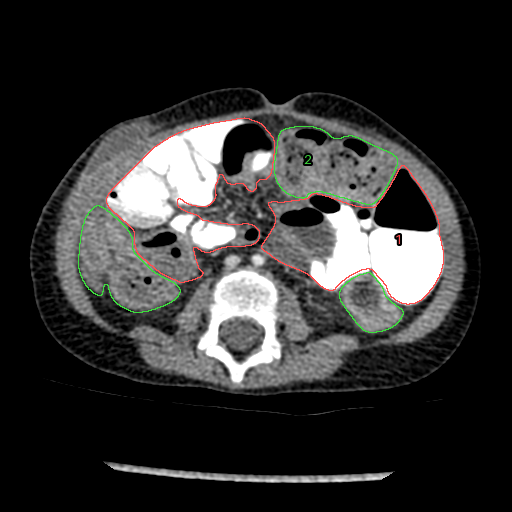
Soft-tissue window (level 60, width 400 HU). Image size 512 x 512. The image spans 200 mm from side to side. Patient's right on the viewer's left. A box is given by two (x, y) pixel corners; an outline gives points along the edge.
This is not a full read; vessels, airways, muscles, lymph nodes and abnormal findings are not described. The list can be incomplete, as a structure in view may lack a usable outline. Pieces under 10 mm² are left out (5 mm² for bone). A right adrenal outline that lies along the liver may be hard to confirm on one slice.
CT, axial slice, 2 y, girl, with intravenous and oral contrast.
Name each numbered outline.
1: small intestine
2: large intestine
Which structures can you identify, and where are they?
Small intestine: outline (244, 117) (261, 123) (273, 137) (270, 175) (260, 179) (256, 188) (250, 191) (242, 183) (227, 183) (220, 174) (215, 185) (215, 198) (209, 205) (191, 205) (179, 198) (177, 204) (203, 220) (252, 224) (259, 230) (259, 238) (251, 245) (227, 246) (210, 252) (194, 247) (198, 267) (203, 273) (195, 279) (179, 282) (160, 273) (137, 253) (133, 230) (108, 207) (106, 197) (154, 146) (168, 137) (189, 128); outline (401, 165) (409, 170) (429, 199) (438, 219) (443, 249) (439, 277) (421, 300) (409, 304) (395, 300) (368, 268) (350, 275) (335, 289) (328, 290) (306, 273) (278, 261) (261, 248) (275, 222) (268, 202) (304, 199) (317, 193) (356, 206) (373, 207)
Large intestine: outline (96, 205) (105, 208) (127, 228) (134, 252) (153, 271) (179, 287) (180, 292) (174, 300) (155, 309) (133, 312) (113, 300) (106, 284) (101, 295) (88, 289) (78, 268) (79, 243) (84, 219); outline (294, 126) (320, 128) (334, 138) (352, 135) (396, 156) (397, 165) (380, 197) (372, 204) (365, 204) (321, 191) (311, 192) (302, 198) (282, 190) (274, 174) (277, 140) (281, 130); (339, 272)-(403, 332)
Bones: outline (241, 270) (263, 276) (276, 290) (277, 300) (273, 308) (274, 338) (279, 344) (279, 357) (247, 367) (241, 380) (236, 382) (231, 378) (229, 368) (221, 360) (208, 355) (206, 350) (200, 349) (198, 345) (209, 329) (212, 319) (211, 308) (216, 302) (214, 292) (217, 284) (223, 277) with a hole (233, 315) (252, 317) (265, 328) (266, 332) (261, 350) (241, 366) (234, 363) (216, 344) (218, 325)
Skin surface: outline (222, 88) (245, 88) (277, 99) (312, 92) (348, 98) (368, 108) (406, 136) (453, 183) (475, 228) (481, 279) (467, 332) (440, 367) (418, 381) (379, 391) (244, 397) (202, 389) (148, 385) (117, 377) (84, 363) (50, 334) (40, 316) (32, 289) (30, 246) (40, 213) (56, 185) (86, 147) (109, 128) (197, 94)